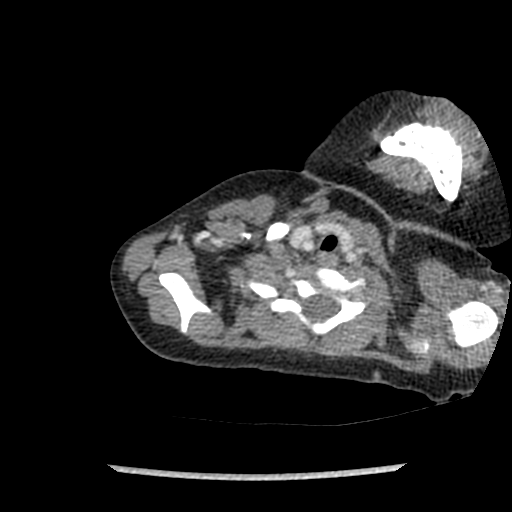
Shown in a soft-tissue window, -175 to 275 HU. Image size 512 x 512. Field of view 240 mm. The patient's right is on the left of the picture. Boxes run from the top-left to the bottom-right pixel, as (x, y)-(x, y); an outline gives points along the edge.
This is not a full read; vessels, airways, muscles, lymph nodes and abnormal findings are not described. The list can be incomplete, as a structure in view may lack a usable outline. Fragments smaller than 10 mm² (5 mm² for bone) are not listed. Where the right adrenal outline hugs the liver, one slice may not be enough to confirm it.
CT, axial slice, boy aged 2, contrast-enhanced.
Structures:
The spinal canal is at (305, 295)-(336, 320). Esophagus at (315, 252)-(337, 267). Skeleton: outline (163, 273) (175, 273) (180, 276) (190, 289) (192, 295) (209, 309) (208, 312) (194, 312) (188, 322) (185, 331) (182, 331) (181, 329) (180, 312) (172, 295) (160, 283) (159, 276); (250, 283)-(277, 298); (266, 223)-(288, 240); (271, 299)-(301, 312); (293, 280)-(315, 297); outline (340, 299) (345, 299) (349, 302) (360, 301) (364, 304) (364, 307) (360, 313) (346, 321) (339, 323) (324, 333) (318, 333) (314, 331) (313, 328) (315, 324) (322, 324) (339, 312) (341, 309) (341, 303) (338, 300); outline (323, 268) (335, 270) (351, 283) (359, 279) (362, 279) (363, 284) (345, 290) (338, 288) (333, 289) (327, 286) (318, 275) (318, 271); outline (413, 123) (424, 127) (439, 127) (448, 131) (456, 145) (459, 146) (462, 155) (461, 177) (457, 194) (452, 200) (445, 198) (438, 191) (430, 172) (424, 172) (427, 168) (422, 162) (411, 156) (388, 154) (382, 149) (382, 140) (389, 135) (393, 136) (404, 126); (448, 301)-(497, 346). Outer skin contour: outline (390, 90) (443, 98) (460, 108) (483, 139) (510, 210) (510, 237) (492, 254) (497, 268) (510, 279) (510, 303) (489, 359) (471, 389) (452, 399) (437, 401) (380, 384) (191, 365) (162, 357) (144, 345) (126, 321) (112, 288) (112, 264) (122, 245) (140, 230) (224, 180) (254, 170) (287, 169) (299, 165) (349, 110) (372, 95).